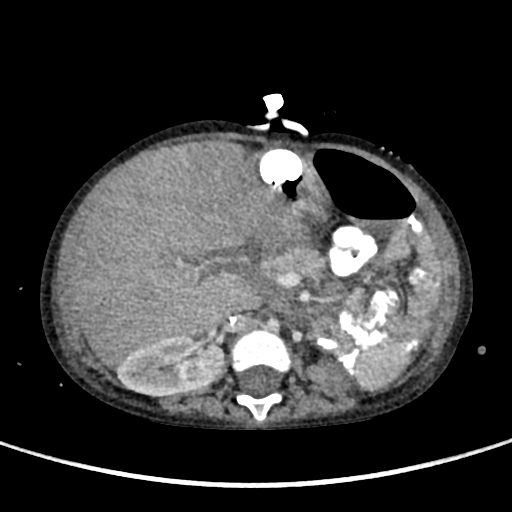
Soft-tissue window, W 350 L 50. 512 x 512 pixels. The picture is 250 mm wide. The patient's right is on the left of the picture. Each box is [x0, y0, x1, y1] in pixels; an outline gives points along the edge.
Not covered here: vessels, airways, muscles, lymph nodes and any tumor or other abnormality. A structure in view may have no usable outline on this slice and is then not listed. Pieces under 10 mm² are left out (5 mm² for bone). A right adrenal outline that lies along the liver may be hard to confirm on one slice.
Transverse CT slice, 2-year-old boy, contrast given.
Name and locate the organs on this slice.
Spinal canal at outline 253,367 268,367 275,371 278,375 277,387 274,390 262,395 254,395 246,391 241,384 241,379 243,374. The liver is at outline 202,141 233,142 253,153 258,178 284,198 289,213 302,221 304,240 280,252 269,251 258,241 219,253 213,265 218,270 239,274 251,282 264,295 263,303 251,310 231,311 201,334 173,335 140,345 110,368 88,344 75,312 71,273 80,231 105,191 131,166 166,148. Spleen at outline 391,344 402,346 406,352 406,360 402,370 395,379 385,387 373,391 364,389 355,377 355,367 358,360 369,350. The stomach is at outline 302,174 305,178 309,195 312,201 325,212 325,217 323,219 312,219 294,215 290,211 288,200 278,190 281,184 288,181 294,182. Pancreas: outline 295,247 310,248 316,250 320,254 325,264 325,272 321,277 307,278 298,271 292,270 284,273 276,279 270,279 261,273 260,265 264,260 276,257. Duodenum: outline 322,317 332,318 335,321 337,327 351,341 352,349 349,352 342,355 334,355 322,350 312,341 309,332 310,327 312,324. The small intestine is at outline 346,225 355,226 373,237 377,243 378,249 376,253 356,272 347,276 339,276 335,274 330,267 329,249 333,231 336,228; outline 416,213 425,223 442,273 441,297 431,332 413,354 399,343 385,343 365,350 355,362 351,375 336,359 354,349 352,339 338,324 338,314 357,285 367,289 370,296 378,286 395,288 399,293 400,311 402,314 406,312 407,276 414,265 416,253 399,263 389,264 383,252 393,233. Large intestine: outline 325,357 331,358 337,362 346,372 350,379 350,386 347,390 337,391 324,387 316,383 308,376 306,372 308,367 311,365 316,365; outline 326,147 350,150 385,166 397,174 415,196 415,211 386,239 380,240 349,220 327,198 309,164 310,151. The right kidney is at outline 180,336 189,337 200,350 211,344 221,350 223,366 221,373 214,380 195,389 169,395 140,393 120,381 118,367 133,351 154,342. The skeleton is at outline 254,331 265,331 274,335 281,341 289,360 286,369 280,370 264,363 253,364 241,370 238,370 234,366 234,348 244,336; outline 273,393 278,394 281,398 278,402 273,403 269,407 265,413 265,416 260,420 254,416 254,414 246,405 239,403 237,400 237,397 239,395 248,395 258,400. Outer skin contour: outline 196,120 227,120 263,131 290,131 302,136 315,132 352,136 400,158 443,199 459,227 469,256 471,311 451,360 418,397 390,413 353,423 301,429 200,429 166,425 119,411 85,391 68,376 48,344 40,316 40,277 56,223 78,189 113,156 145,136.